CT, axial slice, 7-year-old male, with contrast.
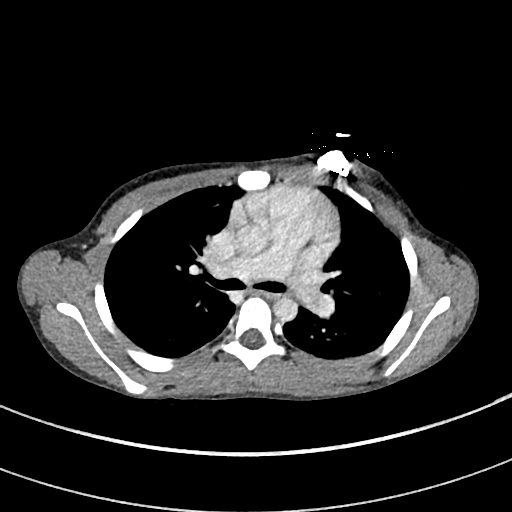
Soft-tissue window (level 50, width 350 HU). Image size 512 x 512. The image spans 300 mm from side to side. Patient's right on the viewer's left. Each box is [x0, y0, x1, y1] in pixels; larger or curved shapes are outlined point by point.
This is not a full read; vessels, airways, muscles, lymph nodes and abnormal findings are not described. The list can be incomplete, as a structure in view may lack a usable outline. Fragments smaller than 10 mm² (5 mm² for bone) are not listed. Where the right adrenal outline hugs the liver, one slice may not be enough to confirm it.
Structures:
[{"structure": "spinal canal", "location": ["[241, 329, 262, 348]"]},
{"structure": "right lung", "location": ["outline 210,186 236,187 241,193 232,200 225,224 217,232 205,234 200,253 193,251 194,262 188,266 187,273 191,276 205,273 216,280 233,278 242,287 219,290 234,309 213,338 183,355 156,355 133,341 114,320 104,289 106,265 114,247 142,217 183,194"]},
{"structure": "left lung", "location": ["outline 334,191 372,214 396,238 407,267 409,289 399,317 376,347 362,353 326,356 293,344 284,334 284,326 293,321 301,310 326,321 336,311 334,289 326,293 322,290 326,282 342,273 340,269 325,268 342,242 340,210 330,196"]},
{"structure": "heart", "location": ["outline 278,185 307,186 319,191 332,203 339,219 339,236 328,258 313,271 287,279 261,277 245,270 234,257 227,237 234,204 251,192"]},
{"structure": "esophagus", "location": ["[262, 292, 279, 299]"]},
{"structure": "skeleton", "location": ["outline 59,303 68,303 76,307 82,317 86,329 102,352 126,376 136,383 144,386 144,390 139,393 130,392 127,390 117,372 97,352 80,323 71,316 66,315 58,310 56,306", "outline 97,285 100,285 103,289 103,293 111,318 111,326 113,330 112,332 104,325 95,306 95,288", "outline 138,210 141,210 141,214 134,224 118,239 112,241 118,228 122,223", "outline 129,350 143,352 152,356 169,359 171,360 171,367 166,371 151,371 146,369 130,355 128,351", "outline 250,298 259,298 267,305 270,311 269,330 272,339 283,349 283,353 281,354 270,354 264,357 252,369 249,369 237,356 227,352 223,348 223,346 233,341 236,341 250,350 259,349 266,344 266,339 256,327 249,327 236,337 236,326 241,307", "[238, 171, 269, 190]", "[275, 323, 281, 333]", "outline 347,188 350,188 362,198 364,198 371,206 371,209 368,209 354,199 347,192", "outline 410,310 411,318 404,334 392,349 384,355 382,355 383,347 388,336 399,320", "outline 444,296 447,296 450,299 450,304 448,308 436,315 429,322 409,353 389,374 386,375 385,373 388,368 400,357 412,342 423,321 437,301", "outline 404,238 410,243 416,256 417,267 414,276 410,272 402,251 402,240"]},
{"structure": "outer skin contour", "location": ["outline 326,151 341,152 378,171 427,228 460,249 473,265 479,287 475,315 461,339 436,363 383,389 350,399 175,399 149,402 128,399 80,379 62,367 43,347 18,296 20,269 40,247 80,230 117,188 146,172 167,166 251,161"]}]